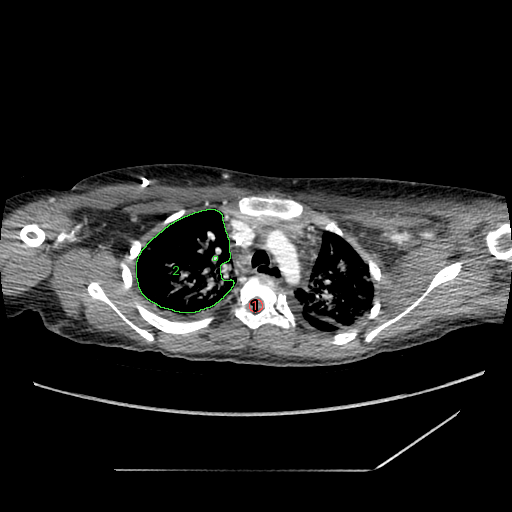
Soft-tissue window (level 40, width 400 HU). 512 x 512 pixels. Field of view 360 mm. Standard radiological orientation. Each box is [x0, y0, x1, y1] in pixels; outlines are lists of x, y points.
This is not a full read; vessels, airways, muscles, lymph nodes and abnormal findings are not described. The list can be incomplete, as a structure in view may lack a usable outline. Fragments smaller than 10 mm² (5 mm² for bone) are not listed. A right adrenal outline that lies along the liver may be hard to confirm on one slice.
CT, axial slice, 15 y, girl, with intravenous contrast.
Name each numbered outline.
1: spinal canal
2: right lung
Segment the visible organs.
Spinal canal: [249, 299, 262, 312]
Right lung: outline 206,209 215,209 222,214 230,258 220,266 220,273 224,280 233,280 233,286 214,305 199,311 179,312 160,307 147,299 138,287 138,255 169,224
Left lung: outline 325,232 339,236 351,246 366,265 367,279 373,286 370,306 349,324 333,321 335,328 329,331 313,326 304,317 304,304 298,297 300,292 304,292 312,294 317,301 326,304 329,304 334,297 328,289 330,280 314,275 312,270
Thymus: [248, 217, 287, 228]
Esophagus: [254, 263, 283, 283]
Skeleton: [19, 224, 45, 246]; outline 92,282 97,283 106,297 128,321 138,328 145,330 151,334 153,339 150,341 146,339 127,323 109,304 103,300 92,297 87,289; [122, 264, 132, 288]; [129, 242, 140, 259]; outline 139,305 149,312 172,322 191,323 207,318 210,318 210,320 204,327 184,334 165,332 143,318 137,307; [165, 210, 183, 223]; outline 252,278 257,278 262,285 267,285 271,282 269,286 275,296 277,297 279,294 285,296 287,306 293,316 293,325 289,320 288,327 266,322 256,328 252,328 236,316 236,310 242,307 240,291 with a hole 256,295 264,301 264,309 257,315 253,315 247,312 243,306 with a hole 276,300 277,307 284,314 283,316 278,314 273,308 273,304; [240, 197, 302, 219]; [326, 222, 341, 234]; [333, 332, 355, 344]; outline 456,263 460,263 460,268 455,277 445,282 442,282 432,288 409,311 380,330 369,341 366,340 366,336 370,332 404,312 419,299 426,292 432,280 438,272 445,267; [370, 261, 380, 279]; [370, 303, 379, 317]; [486, 224, 511, 259]
Outer skin contour: outline 175,163 281,178 382,178 495,194 509,212 511,227 510,296 503,315 492,323 464,327 427,343 353,363 325,367 272,367 250,362 193,361 154,351 79,343 50,330 35,313 12,313 8,310 1,295 0,233 2,213 14,196 31,190 69,188 109,170